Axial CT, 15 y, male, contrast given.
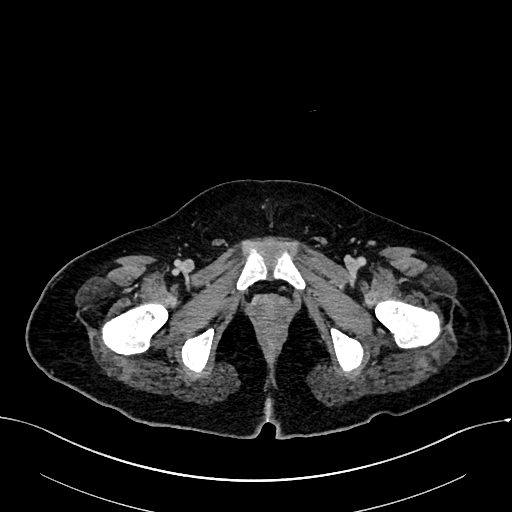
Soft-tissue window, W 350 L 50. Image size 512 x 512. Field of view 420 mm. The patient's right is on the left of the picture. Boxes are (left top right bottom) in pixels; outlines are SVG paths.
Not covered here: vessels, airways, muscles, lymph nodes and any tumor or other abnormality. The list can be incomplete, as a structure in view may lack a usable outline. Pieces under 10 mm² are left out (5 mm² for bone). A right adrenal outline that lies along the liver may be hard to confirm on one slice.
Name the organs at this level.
Prostate, right proximal femur and left proximal femur.
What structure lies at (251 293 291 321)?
Prostate.
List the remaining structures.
- Right proximal femur: (102 304 168 355)
- Left proximal femur: (375 300 440 349)
- Other bones: (181 329 213 371); outline M253 250L261 257V260L265 267V277L257 279L244 289H238L236 286L237 282Z; outline M285 253L289 256L291 262L304 281L305 286L303 288H297L287 280L281 277H275L274 273L276 266L278 264V260Z; outline M332 328L356 340L359 343L363 351V354L358 366L346 371L340 365L333 345L332 335L330 331Z
- Outer skin contour: outline M235 180H293L322 186L366 210L430 234L456 248L489 283L510 323V359L494 373L408 413L378 415L337 433L290 439L280 438L271 427H264L250 439H232L189 429L145 425L55 381L32 360L26 346L28 320L42 291L63 266L105 242L166 218L205 190Z